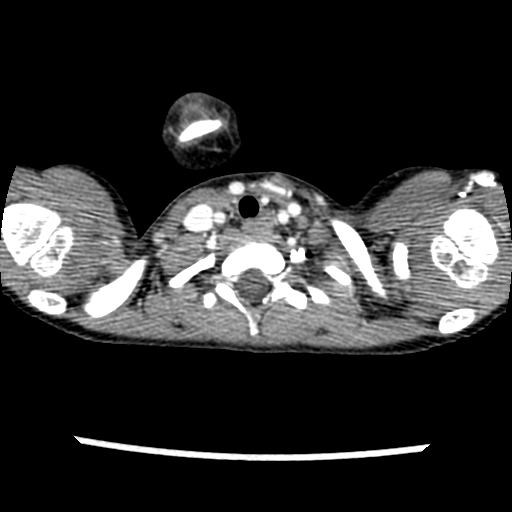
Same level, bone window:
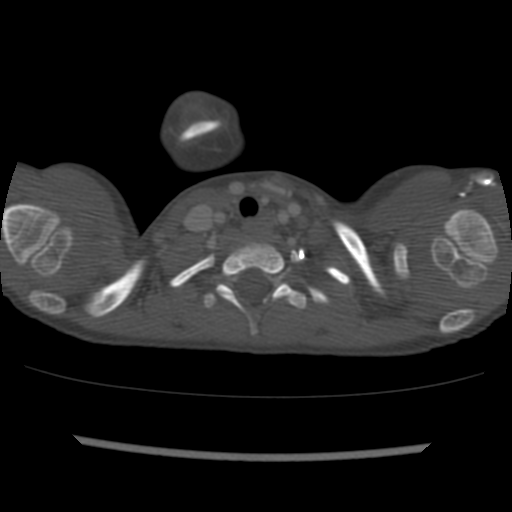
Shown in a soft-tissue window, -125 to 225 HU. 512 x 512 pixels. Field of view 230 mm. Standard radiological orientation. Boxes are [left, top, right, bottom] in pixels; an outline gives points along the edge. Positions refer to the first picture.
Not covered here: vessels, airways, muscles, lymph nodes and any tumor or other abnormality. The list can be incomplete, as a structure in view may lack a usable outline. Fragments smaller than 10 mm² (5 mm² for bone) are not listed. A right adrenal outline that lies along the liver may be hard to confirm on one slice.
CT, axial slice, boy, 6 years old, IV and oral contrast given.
Outlined structures:
The vertebral canal is at [237, 270, 268, 299]. Esophagus at [242, 218, 273, 233]. Bone: outline 19,203 37,205 54,212 60,219 56,229 67,227 71,231 72,244 63,255 61,266 50,275 44,276 37,272 31,266 30,256 25,263 19,264 7,248 3,237 4,211 8,206; [28, 290, 65, 313]; outline 138,260 144,261 141,275 123,302 115,309 99,317 93,317 87,312 85,308 91,300 92,295 100,288 116,280; outline 210,254 214,255 213,264 210,267 202,269 195,273 180,287 175,288 169,284 170,280 181,271; [183, 122, 217, 138]; [204, 293, 215, 307]; outline 219,283 228,283 230,285 229,286 236,298 249,315 254,324 257,330 255,333 251,333 250,320 248,316 231,302 224,299 216,291 216,286; outline 249,242 268,244 275,248 281,255 284,261 283,268 275,274 268,275 275,278 284,272 285,274 280,281 287,283 293,290 305,296 306,305 304,308 298,308 292,305 284,297 273,301 271,294 275,289 274,283 257,267 249,267 241,271 236,275 235,280 223,275 222,264 226,258 233,251 243,247; [308, 286, 329, 303]; [325, 265, 350, 285]; outline 334,221 339,221 348,225 360,237 369,256 373,272 376,275 378,281 381,284 381,288 384,291 382,295 375,291 368,283 363,273 342,243 332,223; [393, 243, 409, 278]; outline 460,209 473,210 480,214 490,225 497,246 496,257 492,262 485,264 487,268 485,279 471,287 458,285 445,270 435,264 431,252 434,238 438,236 447,238 457,248 459,246 444,231 444,223; [439, 309, 474, 332]. The body surface (skin) is at outline 191,93 215,96 233,110 240,134 235,158 239,168 288,174 339,199 353,199 385,176 408,167 475,168 489,172 497,179 510,207 510,302 492,322 472,335 425,351 399,355 254,353 99,343 65,333 18,308 1,292 0,278 1,205 16,174 29,167 83,166 106,179 132,215 140,222 147,222 192,179 168,151 163,138 164,120 169,109 179,98.